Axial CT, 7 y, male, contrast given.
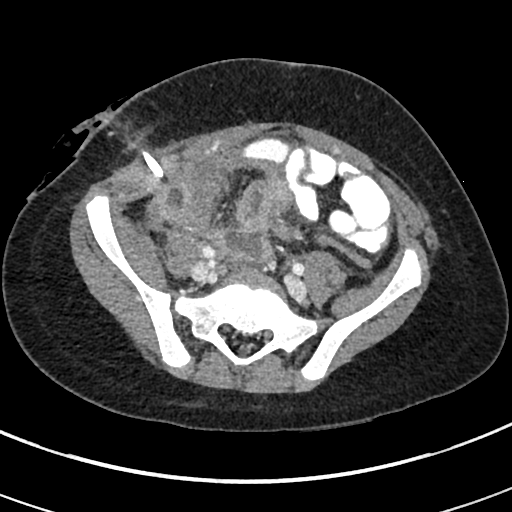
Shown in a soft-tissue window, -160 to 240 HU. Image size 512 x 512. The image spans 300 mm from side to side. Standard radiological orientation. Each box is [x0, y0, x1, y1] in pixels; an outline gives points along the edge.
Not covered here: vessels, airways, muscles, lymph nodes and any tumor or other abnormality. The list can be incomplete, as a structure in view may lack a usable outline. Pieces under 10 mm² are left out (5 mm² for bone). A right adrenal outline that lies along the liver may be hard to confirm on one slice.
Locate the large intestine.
Outline 320,234 327,234 363,254 372,261 372,266 369,269 361,268 335,249 328,246 319,246 316,243 315,238.
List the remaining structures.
Small intestine: outline 270,136 297,140 349,162 381,186 391,206 392,234 380,259 375,261 339,239 328,224 327,218 334,209 352,213 340,194 345,181 340,174 315,188 319,220 313,232 295,243 281,241 271,230 268,233 276,259 276,266 271,271 230,261 196,235 179,233 169,239 164,232 144,228 142,211 151,196 167,181 230,148 with a hole 235,168 262,170 264,174 245,188 238,202 236,224 226,226 216,222 215,217 230,187 229,174
Bones: outline 96,196 105,196 108,199 112,227 121,252 131,269 145,284 169,295 173,330 189,355 189,360 185,364 177,367 164,361 152,319 140,293 132,281 106,255 96,240 86,209 87,204; outline 233,284 243,284 252,290 269,290 292,313 315,322 316,331 289,352 279,347 247,364 234,363 212,342 196,336 192,331 192,321 175,308 176,301 182,296 189,299 203,298 with a hole 223,322 250,333 268,328 274,337 252,356 238,358 216,331; outline 408,249 412,250 417,256 420,268 419,284 399,295 352,330 338,346 323,376 312,380 306,378 301,371 312,358 325,333 336,322 365,308 381,295 398,270 404,253
Skin surface: outline 232,58 265,58 348,70 387,91 429,135 467,194 510,297 510,331 499,354 481,375 450,395 365,423 296,433 239,435 193,431 110,413 58,385 27,357 1,307 0,266 1,249 30,194 81,153 100,130 100,123 112,117 127,98 190,68